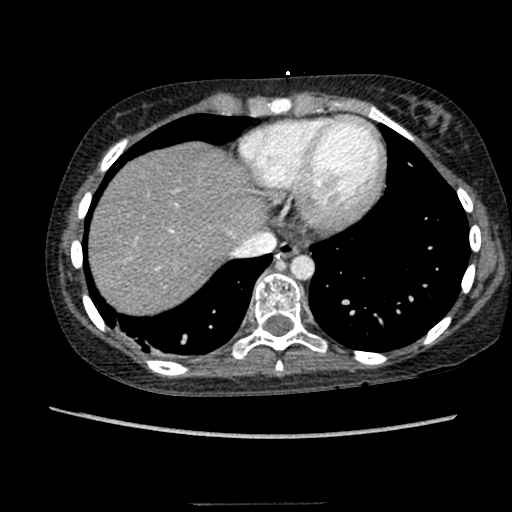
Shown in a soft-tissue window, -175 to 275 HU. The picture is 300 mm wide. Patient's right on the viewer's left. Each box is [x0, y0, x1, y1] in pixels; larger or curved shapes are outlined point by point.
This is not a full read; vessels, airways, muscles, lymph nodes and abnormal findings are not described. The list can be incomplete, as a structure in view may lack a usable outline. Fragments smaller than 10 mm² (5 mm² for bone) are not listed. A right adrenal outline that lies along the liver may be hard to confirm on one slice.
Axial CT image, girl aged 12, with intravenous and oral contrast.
On this slice:
Spinal canal at [264, 316, 291, 335]. Right lung at outline 89,277 97,293 115,313 112,325 109,325 106,322 92,299 90,289 88,286; outline 194,114 233,116 248,118 250,121 228,141 213,143 203,139 186,139 144,151 128,159 102,186 111,166 135,144 159,128; outline 266,255 271,260 253,282 247,307 237,328 225,342 209,351 164,351 152,343 151,337 141,340 137,335 129,335 120,324 120,315 150,319 173,310 198,293 229,262 with a hole 184,331 188,334 188,343 181,346 179,338; 33.1 cm². Left lung: outline 383,125 408,140 455,193 467,221 469,256 457,296 438,321 410,343 385,351 368,351 341,343 316,320 310,307 310,286 316,272 311,248 358,224 385,195 388,143 380,129 with a hole 424,282 429,284 427,289 432,296 431,302 421,286 with a hole 344,297 350,300 349,306 339,303 with a hole 374,311 384,319 384,329 371,314; 73.3 cm². Heart at outline 338,114 359,116 375,127 385,149 386,173 381,192 371,206 349,225 323,236 302,222 288,189 268,188 253,177 238,152 238,143 249,131 271,121; 42.9 cm². The esophagus is at [275, 241, 297, 259]; 1.1 cm². The right breast is at outline 200,81 210,81 214,85 213,91 198,101 120,139 91,160 78,156 78,148 88,131 119,103 157,88; 13.9 cm². Left breast at outline 364,74 413,82 451,102 471,123 484,146 487,155 485,176 479,181 468,178 386,111 330,88 330,82 337,76; 22.6 cm². Liver at outline 194,140 217,146 243,164 271,202 269,225 264,231 238,244 228,258 180,304 151,315 121,313 102,296 90,267 88,240 94,211 108,185 126,163 149,152; 76.5 cm². The bones are at [70, 241, 82, 267]; [78, 193, 91, 217]; outline 84,296 87,296 90,299 102,319 103,329 100,329 88,315 83,302; outline 124,140 126,144 120,154 106,169 103,170 101,168 101,164 104,157 112,148; [148, 361, 185, 375]; outline 273,274 281,274 294,281 301,292 300,322 309,334 319,335 328,342 326,352 320,353 302,343 294,342 283,349 275,349 270,345 260,343 249,349 241,358 236,358 232,354 238,341 250,336 259,328 276,337 285,335 293,329 294,322 282,313 274,313 261,323 255,316 256,287 263,278; [268, 99, 290, 113]; [356, 351, 384, 364]; outline 373,107 405,130 412,138 410,139 385,123 372,118 369,115 369,113; outline 447,317 450,319 450,321 446,328 431,342 425,343 424,341 429,331 444,318; [458, 189, 472, 211]; [462, 265, 474, 292]; [470, 226, 480, 250]. The skin surface is at outline 310,74 386,74 412,80 446,96 473,123 487,149 510,211 510,299 493,342 454,367 436,369 408,379 284,395 165,395 127,385 91,367 72,348 58,322 48,291 44,263 52,207 70,159 88,129 117,102 156,86 214,78 274,79.